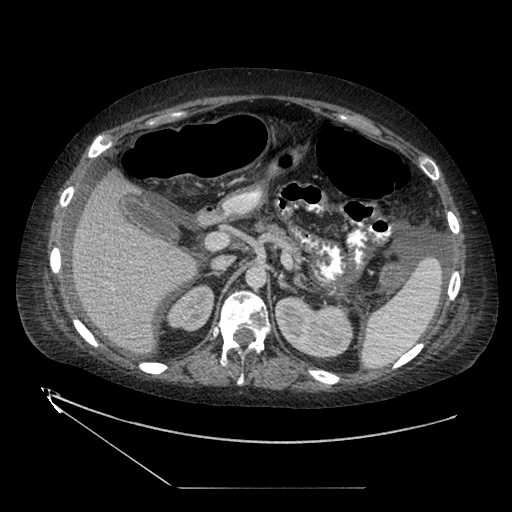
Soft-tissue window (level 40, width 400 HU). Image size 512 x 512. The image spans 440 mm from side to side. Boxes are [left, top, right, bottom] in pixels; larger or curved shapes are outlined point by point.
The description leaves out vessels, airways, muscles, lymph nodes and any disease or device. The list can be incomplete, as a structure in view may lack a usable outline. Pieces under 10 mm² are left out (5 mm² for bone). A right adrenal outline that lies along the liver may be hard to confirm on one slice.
Axial CT image, boy aged 16, IV and oral contrast given.
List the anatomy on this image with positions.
Liver: outline 112,168 116,168 145,196 130,192 123,194 118,201 121,216 139,230 189,254 196,266 193,277 169,292 156,306 151,322 154,346 147,354 128,353 112,343 89,317 73,282 72,247 80,214 97,181; about 94.1 cm² on this slice. Large intestine: outline 236,112 256,113 269,128 267,151 249,167 210,180 182,176 147,181 134,179 122,169 119,157 137,134; outline 329,123 352,128 398,151 413,170 408,184 398,193 381,201 352,199 336,192 321,176 313,158 316,134; outline 391,261 399,262 405,265 408,269 408,275 402,283 392,287 384,287 380,283 380,272 382,268; about 102.9 cm² on this slice. The gallbladder is at outline 126,195 135,196 169,217 181,230 182,234 180,239 176,242 171,242 143,229 130,221 123,214 120,208 121,200; about 11.2 cm² on this slice. Right kidney: outline 200,284 207,285 213,291 212,309 206,321 199,328 193,331 188,331 181,327 171,327 167,322 167,314 170,308 189,290; about 11.5 cm² on this slice. Duodenum: outline 214,203 214,209 216,214 224,221 214,222 203,227 199,226 195,220 196,213 205,206; about 3.1 cm² on this slice. The stomach is at outline 289,147 293,147 299,152 300,159 288,171 277,174 270,179 268,196 265,203 258,210 249,215 238,218 223,217 218,211 217,206 219,202 231,193 249,186 258,180 267,170 274,156 279,151; about 15.0 cm² on this slice. Spinal canal at outline 241,329 248,329 254,332 254,338 252,342 249,344 241,345 234,339 234,333. Pancreas at outline 261,220 270,220 281,225 286,230 288,236 295,245 292,245 285,239 273,233 256,232 253,228 253,225; about 3.4 cm² on this slice. Small intestine: outline 292,180 320,186 327,198 336,203 352,201 378,205 393,219 393,234 344,293 330,295 312,283 306,255 274,209 276,188; about 61.2 cm² on this slice. The left kidney is at outline 288,296 299,298 315,310 331,305 340,307 352,328 352,338 347,347 341,353 333,356 313,356 294,347 282,334 275,317 277,302; about 25.4 cm² on this slice. Spleen at outline 432,256 439,261 442,276 433,316 418,338 402,354 381,367 366,367 362,363 361,355 369,315 399,292 422,259; about 35.9 cm² on this slice. The skeleton is at outline 54,248 57,248 60,252 61,262 60,268 57,272 53,271 50,265 50,254; outline 69,187 72,187 74,189 73,194 67,205 62,206 60,204 60,197 62,193; outline 76,319 92,334 97,343 96,346 89,343 76,329 73,321; outline 98,136 103,137 100,141 102,145 106,145 110,142 111,144 109,147 95,157 90,157 88,155 89,149; outline 144,362 161,363 166,366 166,368 157,374 148,373 142,370 139,366; outline 236,292 248,292 261,299 267,313 269,330 263,340 264,348 258,352 254,348 248,348 249,345 256,340 254,331 246,326 249,325 248,323 241,324 233,334 233,340 238,347 231,347 226,352 226,363 223,365 220,360 222,358 224,339 218,324 220,322 224,302; [238, 375, 243, 384]; outline 310,370 322,370 328,372 337,376 338,380 331,384 325,384 317,380 309,372; outline 420,343 423,346 415,356 400,366 395,368 393,366 404,353 410,350 416,344; outline 426,158 432,161 436,166 439,173 437,179 432,179 421,167 420,165 422,161; outline 448,212 451,212 458,221 459,230 457,233 454,233 450,229 447,220; outline 454,272 458,273 460,284 459,289 454,298 450,299 447,292 449,281. The outer skin contour is at outline 234,67 301,70 359,84 405,108 447,151 481,212 497,275 495,327 486,347 467,369 391,399 352,407 215,406 170,401 126,389 55,361 32,344 18,312 16,272 30,208 60,153 97,114 136,90 189,72.